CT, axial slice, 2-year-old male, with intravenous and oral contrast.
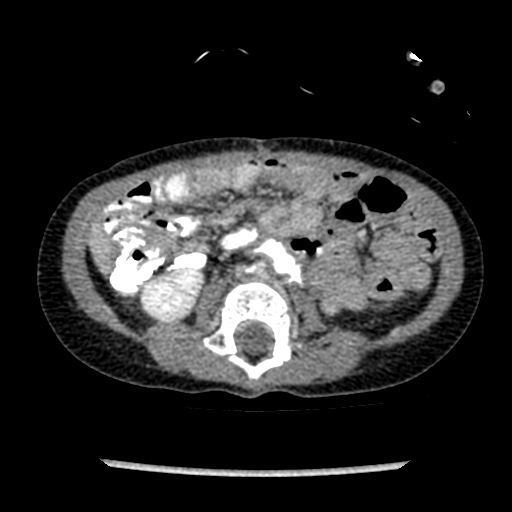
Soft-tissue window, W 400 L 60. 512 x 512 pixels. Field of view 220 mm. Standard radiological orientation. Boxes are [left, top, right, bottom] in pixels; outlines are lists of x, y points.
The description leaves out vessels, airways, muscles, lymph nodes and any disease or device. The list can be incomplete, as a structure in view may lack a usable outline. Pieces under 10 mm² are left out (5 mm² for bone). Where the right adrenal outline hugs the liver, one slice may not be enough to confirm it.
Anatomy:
[{"structure": "liver", "location": ["[90, 215, 110, 274]"]},
{"structure": "small intestine", "location": ["outline 265,157 358,168 393,176 405,183 429,213 444,244 443,252 426,282 417,289 375,305 348,308 311,289 299,255 256,220 226,228 205,248 179,246 180,239 176,235 145,221 156,208 210,194 233,192 251,195 262,181"]},
{"structure": "large intestine", "location": ["outline 240,160 262,164 261,176 249,191 212,189 187,199 155,204 142,219 146,225 173,237 177,248 203,252 207,258 203,267 182,265 159,271 130,296 109,284 118,252 118,246 107,235 103,222 102,211 110,200 157,174", "outline 246,224 260,225 272,236 283,242 295,254 301,266 302,288 272,271 265,259 251,249 241,248 233,251 225,251 219,247 219,240 223,234"]},
{"structure": "right kidney", "location": ["[142, 268, 202, 320]"]},
{"structure": "left kidney", "location": ["[322, 300, 337, 313]"]},
{"structure": "bones", "location": ["outline 251,282 260,282 277,292 285,302 287,307 285,313 289,317 287,336 290,347 289,359 279,366 267,369 257,378 251,378 242,367 231,361 230,354 221,355 208,349 204,344 204,339 209,338 221,327 222,309 228,294 237,286 with a hole 248,318 265,322 273,331 275,338 273,356 256,366 247,364 234,354 236,347 232,334 238,323"]},
{"structure": "skin surface", "location": ["outline 224,136 305,136 356,142 397,156 445,185 471,217 483,255 480,298 471,321 454,346 426,371 394,387 319,399 288,395 241,398 220,393 153,389 111,378 77,359 52,330 38,294 40,243 56,207 81,181 130,156 177,142"]}]